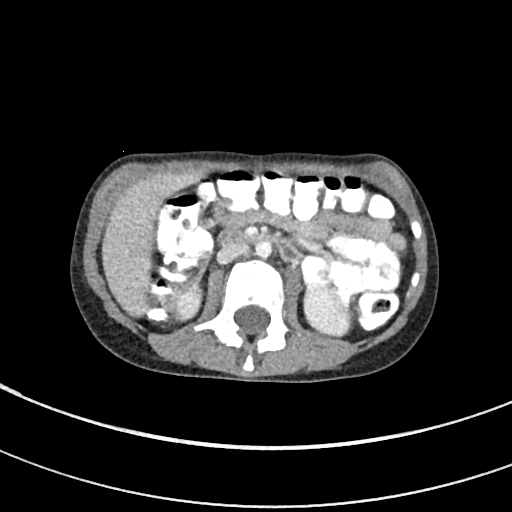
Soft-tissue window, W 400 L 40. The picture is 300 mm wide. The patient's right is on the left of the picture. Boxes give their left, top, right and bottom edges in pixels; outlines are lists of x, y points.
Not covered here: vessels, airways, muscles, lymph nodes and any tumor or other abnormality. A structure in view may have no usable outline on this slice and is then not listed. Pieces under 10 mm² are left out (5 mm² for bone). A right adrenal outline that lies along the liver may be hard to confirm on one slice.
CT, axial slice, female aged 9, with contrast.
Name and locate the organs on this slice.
Liver: outline (174, 170) (200, 170) (204, 175) (164, 196) (155, 208) (148, 305) (143, 315) (134, 316) (122, 307) (106, 280) (101, 255) (104, 231) (112, 205) (126, 186) (144, 176)
Duodenum: outline (227, 228) (236, 228) (242, 230) (250, 236) (261, 233) (279, 236) (293, 244) (300, 250) (302, 255) (294, 261) (286, 261) (279, 255) (276, 245) (272, 241) (267, 240) (261, 240) (254, 245) (236, 242) (221, 245) (219, 242) (219, 233) (223, 229)
Small bowel: outline (217, 200) (228, 213) (261, 210) (299, 222) (310, 222) (323, 211) (390, 221) (393, 231) (402, 233) (406, 240) (406, 251) (400, 259) (400, 281) (392, 290) (358, 292) (348, 314) (326, 285) (304, 284) (302, 260) (323, 248) (326, 245) (323, 241) (301, 239) (262, 222) (220, 227) (209, 208) (210, 203)
Large bowel: outline (237, 168) (357, 175) (372, 190) (391, 201) (395, 215) (382, 219) (362, 213) (322, 209) (313, 219) (298, 220) (266, 209) (230, 212) (219, 199) (212, 200) (206, 205) (214, 235) (214, 248) (207, 267) (197, 281) (183, 288) (176, 297) (172, 308) (176, 324) (166, 330) (155, 328) (146, 321) (146, 317) (152, 283) (154, 227) (160, 203) (213, 172); left=355, top=292, right=399, bottom=330
Right kidney: left=174, top=285, right=202, bottom=320
Left kidney: left=304, top=285, right=350, bottom=336
Bone: outline (253, 260) (262, 261) (272, 267) (281, 279) (283, 298) (281, 316) (286, 328) (283, 335) (285, 344) (281, 349) (262, 352) (258, 350) (258, 341) (268, 334) (266, 329) (271, 316) (264, 307) (256, 303) (243, 305) (233, 314) (233, 320) (238, 326) (235, 332) (242, 339) (238, 347) (222, 342) (213, 329) (194, 328) (212, 320) (221, 311) (226, 285) (233, 267); left=243, top=356, right=253, bottom=370; left=412, top=222, right=421, bottom=237; left=412, top=274, right=418, bottom=285
Body surface (skin): outline (186, 150) (227, 150) (251, 154) (280, 151) (371, 153) (399, 166) (417, 188) (427, 208) (439, 261) (433, 311) (414, 345) (397, 361) (373, 373) (304, 383) (239, 381) (161, 373) (133, 365) (103, 346) (80, 313) (70, 279) (72, 242) (84, 199) (99, 174) (123, 156)